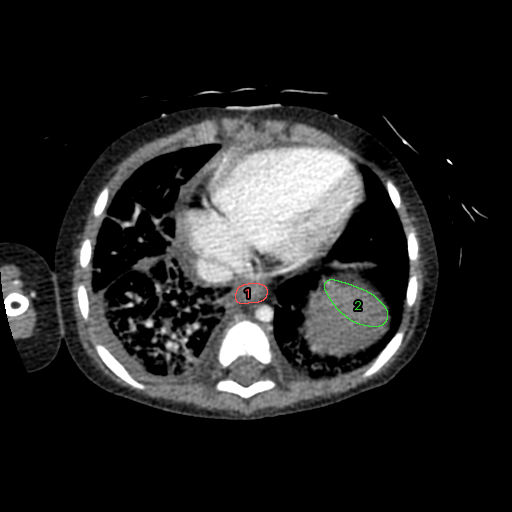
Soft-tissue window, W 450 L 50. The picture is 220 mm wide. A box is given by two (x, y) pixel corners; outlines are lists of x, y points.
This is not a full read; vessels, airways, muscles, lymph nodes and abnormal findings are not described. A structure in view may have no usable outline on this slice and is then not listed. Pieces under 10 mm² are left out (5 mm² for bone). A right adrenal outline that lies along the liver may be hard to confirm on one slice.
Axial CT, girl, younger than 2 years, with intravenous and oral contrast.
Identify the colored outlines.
1: esophagus
2: liver
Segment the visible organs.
Vertebral canal: outline (240, 356) (249, 356) (255, 358) (260, 363) (262, 370) (259, 378) (255, 382) (245, 385) (237, 382) (230, 375) (230, 367) (232, 363)
Right lung: outline (199, 144) (211, 144) (215, 152) (195, 176) (187, 197) (175, 214) (171, 250) (193, 280) (206, 286) (227, 287) (229, 291) (221, 322) (201, 355) (181, 374) (156, 376) (144, 371) (128, 357) (108, 328) (102, 304) (90, 282) (94, 239) (110, 197) (133, 169) (166, 150)
Left lung: outline (303, 274) (317, 275) (320, 279) (319, 283) (307, 299) (303, 310) (303, 322) (297, 340) (289, 350) (283, 351) (277, 344) (273, 332) (274, 311) (277, 303) (276, 291) (286, 280); outline (368, 197) (374, 199) (390, 218) (401, 225) (407, 246) (407, 286) (397, 323) (384, 340) (390, 329) (391, 318) (380, 294) (359, 273) (368, 264) (343, 263) (332, 257) (340, 238)
Heart: outline (292, 145) (338, 150) (357, 170) (363, 198) (350, 210) (338, 236) (312, 258) (280, 274) (260, 277) (243, 273) (222, 283) (201, 279) (197, 272) (197, 258) (181, 231) (183, 211) (203, 209) (212, 204) (210, 180) (217, 164) (227, 156) (245, 148)
Esophagus: outline (248, 283) (259, 283) (264, 285) (267, 289) (266, 297) (258, 302) (237, 302) (235, 299) (235, 293) (237, 288) (243, 284)
Liver: outline (329, 279) (351, 284) (373, 294) (387, 310) (386, 321) (379, 326) (368, 326) (356, 323) (347, 318) (335, 307) (324, 289) (324, 283)
Bone: (4, 293)-(28, 316); (78, 286)-(88, 317); (80, 240)-(91, 266); (94, 190)-(107, 215); outline (97, 346) (102, 346) (106, 349) (123, 367) (128, 375) (142, 387) (136, 387) (117, 375) (104, 362) (98, 353); outline (228, 380) (235, 382) (245, 388) (259, 381) (270, 381) (273, 383) (273, 386) (269, 389) (258, 391) (248, 397) (243, 397) (237, 393) (221, 390) (218, 388) (218, 384) (220, 382); outline (244, 321) (252, 323) (256, 329) (266, 337) (270, 354) (269, 361) (264, 363) (253, 355) (246, 353) (243, 355) (238, 355) (225, 366) (222, 364) (219, 358) (222, 343) (228, 331) (239, 322); outline (397, 334) (401, 334) (401, 340) (396, 350) (377, 370) (369, 375) (366, 375) (366, 372) (375, 363) (381, 353); (388, 183)-(400, 207); (407, 276)-(417, 304); (408, 233)-(417, 259)
Body surface (skin): outline (267, 103) (310, 106) (359, 126) (383, 143) (409, 176) (427, 212) (438, 259) (438, 281) (431, 316) (423, 339) (410, 360) (386, 382) (347, 399) (306, 411) (257, 419) (216, 419) (173, 413) (100, 387) (66, 358) (60, 357) (39, 366) (27, 362) (1, 307) (1, 242) (38, 251) (48, 250) (54, 244) (70, 201) (89, 168) (111, 143) (132, 128) (162, 114) (191, 106)